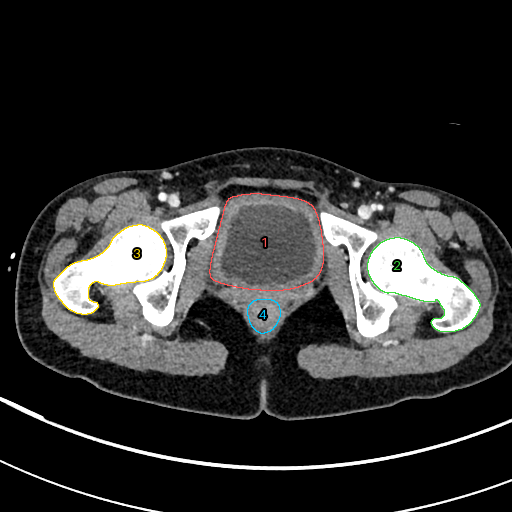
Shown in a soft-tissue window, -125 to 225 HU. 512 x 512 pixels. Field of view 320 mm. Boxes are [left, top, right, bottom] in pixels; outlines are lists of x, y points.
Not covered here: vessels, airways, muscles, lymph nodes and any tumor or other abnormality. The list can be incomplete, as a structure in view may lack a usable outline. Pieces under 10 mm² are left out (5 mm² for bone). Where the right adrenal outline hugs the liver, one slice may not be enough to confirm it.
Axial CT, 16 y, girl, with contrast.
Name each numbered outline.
1: bladder
2: upper left femur
3: upper right femur
4: rectum
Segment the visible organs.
Upper right femur at outline 137,224 156,231 165,244 165,261 157,275 145,281 115,285 95,281 88,288 88,297 97,302 98,307 87,314 68,309 54,291 54,279 70,264 98,255 117,233; area 19.9 cm². The bladder is at outline 250,193 298,198 313,206 321,229 323,263 312,281 290,289 260,290 227,285 210,277 212,252 226,201 232,196; area 36.9 cm². Rectum: [247, 299, 280, 333]; area 3.7 cm². The upper left femur is at outline 394,237 413,242 432,268 458,278 474,293 480,306 468,325 455,331 439,331 430,322 444,314 436,299 423,301 394,292 387,293 373,283 367,270 370,253 380,242; area 20.6 cm². Remaining bones at outline 211,207 219,209 214,230 202,240 195,236 188,240 184,254 185,267 176,294 173,317 166,325 157,326 145,318 143,306 133,289 138,284 154,280 165,271 169,272 172,269 174,251 161,225 163,222; outline 323,212 351,222 377,236 360,258 361,279 380,293 390,293 397,304 389,316 387,328 377,335 364,336 357,328 355,302 349,279 348,248 344,243 335,246 326,239 320,217. Body surface (skin): outline 258,146 313,154 376,180 437,188 470,202 484,212 511,245 510,367 484,381 432,399 406,401 384,409 339,417 284,421 265,416 249,419 213,417 125,399 61,375 40,364 27,352 18,336 14,319 16,266 30,227 59,194 109,172 149,171 218,152.